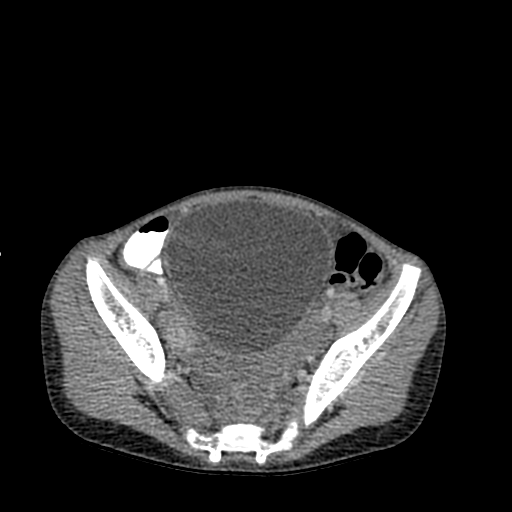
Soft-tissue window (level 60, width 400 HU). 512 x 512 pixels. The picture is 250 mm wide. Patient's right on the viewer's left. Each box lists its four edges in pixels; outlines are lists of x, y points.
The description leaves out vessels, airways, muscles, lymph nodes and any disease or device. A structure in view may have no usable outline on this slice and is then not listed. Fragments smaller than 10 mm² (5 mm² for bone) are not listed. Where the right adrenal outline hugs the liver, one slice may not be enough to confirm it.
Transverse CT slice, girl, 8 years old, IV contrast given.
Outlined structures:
Small bowel: outline (169, 212) (172, 213) (172, 216) (163, 235) (159, 256) (163, 273) (157, 275) (131, 269) (123, 265) (120, 261) (120, 253) (129, 237) (141, 225) (153, 217); area 4.7 cm². Large bowel: outline (318, 302) (320, 303) (319, 317) (328, 331) (325, 343) (298, 374) (292, 377) (271, 370) (267, 364) (272, 356) (294, 337); outline (343, 226) (358, 230) (383, 256) (385, 274) (377, 288) (373, 290) (351, 290) (334, 288) (328, 285) (334, 261) (336, 236); area 11.6 cm². Bladder at outline (224, 199) (260, 200) (297, 208) (315, 217) (331, 239) (329, 271) (307, 313) (283, 342) (264, 353) (239, 355) (213, 346) (177, 297) (164, 264) (164, 243) (175, 218) (190, 206); area 48.4 cm². The rectum is at outline (199, 372) (228, 372) (243, 376) (284, 379) (293, 387) (291, 405) (286, 414) (274, 423) (217, 421) (209, 415) (202, 400) (188, 382) (189, 375); area 10.4 cm². Bone: outline (95, 258) (116, 289) (154, 329) (164, 355) (163, 375) (158, 381) (152, 382) (135, 365) (98, 313) (90, 294) (86, 274) (88, 261); outline (292, 422) (295, 422) (297, 425) (297, 433) (293, 438) (288, 440) (291, 444) (290, 447) (288, 449) (270, 452) (261, 463) (255, 458) (256, 452) (251, 449) (247, 451) (230, 451) (223, 449) (220, 451) (219, 460) (212, 461) (209, 458) (210, 452) (207, 449) (195, 450) (187, 439) (188, 430) (190, 429) (203, 440) (221, 433) (226, 426) (251, 424) (262, 429) (258, 436) (261, 441) (268, 445) (276, 444) (283, 438) (283, 434) (291, 427) (290, 424); outline (404, 264) (420, 270) (405, 312) (391, 333) (352, 378) (357, 380) (351, 381) (314, 420) (306, 424) (304, 409) (311, 378) (324, 356) (333, 343) (372, 318) (396, 286). Body surface (skin): outline (233, 185) (274, 187) (318, 200) (413, 253) (430, 270) (445, 313) (443, 357) (424, 418) (415, 431) (399, 444) (369, 457) (297, 474) (202, 474) (163, 467) (98, 448) (70, 430) (54, 411) (44, 379) (40, 317) (48, 284) (65, 255) (85, 238) (145, 218) (188, 194).